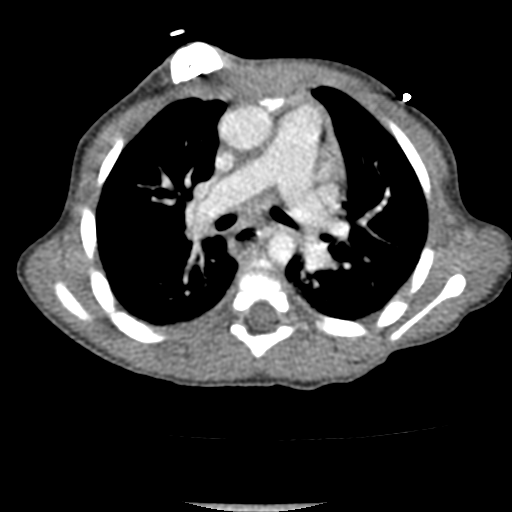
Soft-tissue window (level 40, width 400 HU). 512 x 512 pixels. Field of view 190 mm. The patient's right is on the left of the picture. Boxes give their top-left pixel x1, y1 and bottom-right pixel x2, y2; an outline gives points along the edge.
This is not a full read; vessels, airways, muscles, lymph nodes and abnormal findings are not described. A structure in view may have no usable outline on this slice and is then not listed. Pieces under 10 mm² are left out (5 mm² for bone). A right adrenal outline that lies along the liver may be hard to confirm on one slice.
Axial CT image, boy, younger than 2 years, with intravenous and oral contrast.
Structures:
Right lung: outline [190, 98, 205, 102, 218, 100, 225, 105, 216, 124, 217, 147, 212, 171, 206, 179, 193, 183, 190, 169, 183, 178, 185, 193, 176, 189, 162, 172, 159, 186, 171, 195, 158, 201, 167, 206, 178, 201, 184, 205, 183, 235, 190, 244, 181, 275, 185, 286, 194, 267, 204, 270, 207, 255, 203, 242, 207, 239, 220, 237, 236, 268, 222, 296, 212, 306, 191, 317, 154, 323, 132, 313, 114, 293, 99, 252, 96, 213, 104, 184, 126, 146, 165, 107]. The esophagus is at x1=228 y1=222 x2=266 y2=257. The spinal canal is at x1=246 y1=302 x2=275 y2=331. Left lung: outline [322, 86, 339, 90, 354, 99, 395, 140, 416, 175, 427, 209, 427, 233, 413, 270, 379, 309, 354, 319, 321, 312, 286, 276, 286, 267, 294, 258, 301, 264, 303, 278, 318, 271, 335, 270, 340, 264, 330, 247, 346, 242, 352, 228, 344, 207, 348, 191, 344, 158, 331, 117, 312, 93]. Bones at x1=57 y1=284 x2=87 y2=318; x1=81 y1=210 x2=95 y2=256; outline [95, 272, 99, 273, 108, 284, 112, 297, 112, 306, 114, 308, 114, 312, 117, 314, 124, 313, 144, 325, 158, 337, 157, 339, 150, 342, 139, 341, 129, 336, 120, 329, 113, 320, 112, 316, 100, 304, 93, 292, 91, 277, 92, 274]; x1=99 y1=140 x2=122 y2=182; outline [235, 324, 243, 326, 246, 332, 250, 336, 254, 337, 259, 335, 271, 334, 281, 326, 291, 327, 293, 328, 293, 330, 288, 336, 276, 342, 261, 355, 256, 356, 251, 349, 231, 331, 231, 327]; x1=233 y1=274 x2=288 y2=312; x1=255 y1=262 x2=267 y2=266; x1=322 y1=319 x2=363 y2=336; x1=378 y1=301 x2=406 y2=326; outline [392, 125, 395, 126, 405, 135, 424, 165, 429, 180, 429, 186, 427, 191, 423, 187, 415, 169, 393, 132, 391, 128]; outline [456, 274, 460, 274, 465, 280, 465, 285, 461, 292, 456, 296, 451, 296, 443, 299, 433, 306, 396, 339, 392, 339, 392, 334, 430, 304, 441, 293, 448, 280]; x1=412 y1=250 x2=432 y2=291. Skin surface at outline [190, 43, 209, 44, 249, 57, 306, 57, 347, 65, 373, 77, 420, 111, 449, 144, 467, 205, 484, 220, 510, 232, 510, 286, 442, 337, 401, 351, 354, 379, 309, 389, 202, 387, 172, 383, 117, 366, 60, 331, 25, 292, 19, 276, 21, 258, 59, 214, 76, 149, 87, 130, 166, 57].